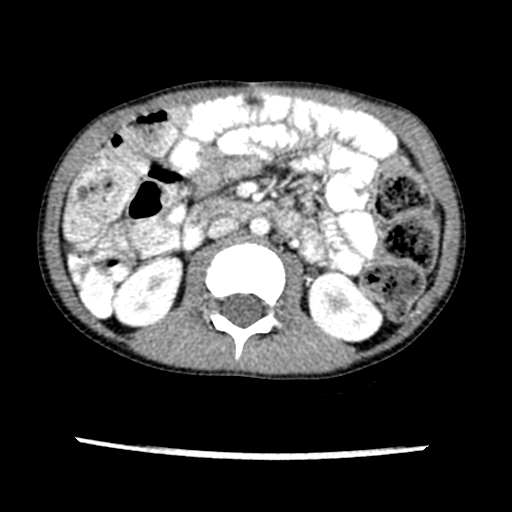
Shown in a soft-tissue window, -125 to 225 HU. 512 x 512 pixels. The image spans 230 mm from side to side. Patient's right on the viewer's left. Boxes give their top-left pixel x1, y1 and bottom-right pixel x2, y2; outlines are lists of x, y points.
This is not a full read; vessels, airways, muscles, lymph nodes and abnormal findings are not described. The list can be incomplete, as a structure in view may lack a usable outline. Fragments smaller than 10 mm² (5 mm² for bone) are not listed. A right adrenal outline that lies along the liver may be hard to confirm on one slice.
Axial CT image, 6-year-old male, IV and oral contrast given.
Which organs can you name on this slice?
Large intestine, right kidney, small intestine, duodenum, spinal canal, pancreas and left kidney.
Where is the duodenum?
Outline [213, 198, 235, 200, 247, 210, 254, 212, 262, 212, 274, 204, 290, 206, 300, 216, 299, 229, 291, 237, 286, 237, 266, 217, 253, 216, 244, 218, 232, 214, 220, 214, 208, 222, 205, 238, 201, 244, 191, 251, 185, 251, 182, 246, 182, 229, 188, 213, 200, 202].
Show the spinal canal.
At x1=222 y1=297 x2=261 y2=327.
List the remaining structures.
Large intestine: outline [163, 106, 181, 106, 186, 111, 165, 156, 186, 182, 179, 243, 170, 251, 136, 261, 113, 290, 111, 314, 106, 319, 98, 319, 83, 303, 68, 268, 62, 233, 66, 196, 81, 169, 122, 124, 142, 112]; x1=237 y1=94 x2=264 y2=107; outline [394, 154, 403, 155, 417, 168, 439, 214, 435, 263, 426, 276, 425, 289, 406, 318, 399, 323, 392, 322, 358, 283, 362, 270, 376, 258, 382, 227, 371, 207, 377, 168, 381, 161]
Right kidney: outline [172, 256, 181, 261, 182, 272, 175, 297, 167, 313, 151, 325, 123, 324, 117, 318, 113, 308, 114, 296, 118, 288, 140, 268, 161, 258]
Small intestine: outline [227, 94, 232, 94, 236, 104, 243, 109, 262, 109, 272, 96, 354, 109, 369, 114, 391, 130, 396, 147, 378, 161, 367, 203, 377, 231, 375, 254, 355, 275, 310, 265, 300, 252, 302, 226, 326, 203, 325, 183, 319, 176, 300, 173, 290, 164, 277, 163, 262, 173, 250, 175, 201, 197, 194, 195, 189, 179, 171, 163, 170, 155, 191, 107, 200, 101]
Pancreas: x1=240 y1=200 x2=266 y2=210
Left kidney: outline [332, 272, 348, 278, 379, 311, 381, 324, 369, 337, 359, 341, 338, 339, 326, 333, 314, 321, 308, 301, 310, 288, 318, 277]
Bones: outline [246, 243, 262, 245, 281, 264, 284, 282, 273, 305, 252, 292, 235, 292, 220, 297, 215, 296, 206, 283, 207, 270, 214, 257, 226, 248]; outline [213, 314, 219, 314, 235, 326, 243, 329, 249, 327, 269, 314, 272, 315, 277, 323, 272, 325, 267, 332, 257, 332, 250, 335, 243, 343, 241, 352, 239, 356, 236, 358, 236, 346, 233, 337, 226, 331, 219, 330, 216, 328, 211, 318]
Skin surface: outline [216, 79, 249, 82, 301, 80, 341, 86, 408, 109, 433, 134, 450, 166, 461, 197, 465, 217, 465, 252, 457, 283, 447, 303, 431, 324, 405, 348, 364, 369, 320, 380, 280, 381, 187, 375, 148, 367, 110, 351, 80, 332, 58, 309, 40, 271, 37, 226, 44, 189, 67, 145, 88, 122, 118, 104, 177, 84]